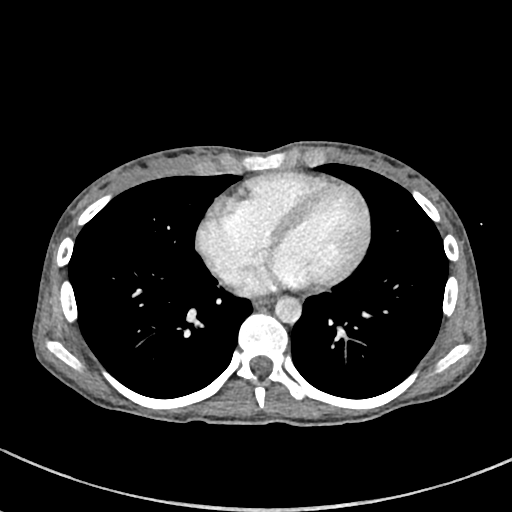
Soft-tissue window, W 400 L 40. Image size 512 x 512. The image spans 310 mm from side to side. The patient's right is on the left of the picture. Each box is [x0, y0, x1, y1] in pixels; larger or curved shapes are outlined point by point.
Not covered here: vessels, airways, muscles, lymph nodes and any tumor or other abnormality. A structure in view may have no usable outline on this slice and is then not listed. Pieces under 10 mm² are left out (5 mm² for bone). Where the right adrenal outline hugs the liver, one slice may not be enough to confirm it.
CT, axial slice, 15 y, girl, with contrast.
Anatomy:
[{"structure": "vertebral canal", "location": ["[251, 356, 271, 377]"]},
{"structure": "right lung", "location": ["outline 225,174 235,176 237,180 218,193 203,212 195,228 193,249 216,280 217,289 247,300 251,312 239,324 227,366 204,387 176,397 143,395 119,381 102,364 82,334 68,270 76,239 111,200 131,188 175,176 with a hole 137,287 144,292 132,298 131,293 with a hole 192,306 198,310 197,317 206,327 198,330 193,327 192,334 185,338 176,328 188,324 185,313"]},
{"structure": "left lung", "location": ["outline 326,164 363,168 404,188 433,223 447,259 441,321 432,344 404,379 382,393 359,399 341,397 315,387 304,378 292,359 292,329 302,315 306,300 330,294 333,288 351,277 363,263 372,240 372,215 365,197 351,183 322,171 320,168 with a hole 363,309 373,317 363,318 360,315 with a hole 345,321 348,323 344,328 347,334 366,345 349,340 348,356 344,361 343,341 337,342 332,350 329,346 335,326"]},
{"structure": "heart", "location": ["outline 270,170 324,174 352,187 362,197 369,218 368,244 359,262 340,281 316,291 278,290 243,297 228,289 198,252 198,229 214,201 245,177"]},
{"structure": "esophagus", "location": ["[253, 297, 275, 308]"]},
{"structure": "right breast", "location": ["outline 183,154 194,154 197,156 197,159 186,166 158,171 128,181 96,198 75,215 71,214 75,205 91,187 118,168 141,158 151,156 167,157"]},
{"structure": "left breast", "location": ["outline 382,161 391,163 402,168 423,180 435,191 439,199 437,201 434,201 414,187 387,173 379,166 380,162"]},
{"structure": "bone", "location": ["outline 48,342 59,343 77,360 79,366 73,367 66,363 49,349 47,345", "[57, 238, 72, 265]", "[60, 282, 76, 321]", "outline 105,196 109,196 107,202 86,222 82,224 78,223 79,217 82,213 93,203", "outline 255,314 269,316 279,323 287,338 281,353 283,358 289,357 304,380 321,392 339,398 363,400 390,391 413,374 416,374 415,378 400,394 384,404 372,408 346,408 305,394 297,399 285,384 270,379 273,362 267,355 259,354 248,362 254,379 238,375 242,367 240,360 210,396 176,408 157,409 143,406 126,397 104,375 105,372 129,390 148,398 167,400 197,392 208,386 229,366 235,352 241,354 244,351 239,343 240,329", "[246, 154, 282, 169]", "[255, 387, 265, 407]", "outline 414,192 418,192 421,194 437,210 439,215 439,219 437,221 431,218 415,199", "outline 459,345 468,346 467,352 453,363 438,371 437,370 439,369 439,362 456,346", "[443, 277, 458, 315]", "[444, 235, 458, 260]"]},
{"structure": "body surface (skin)", "location": ["outline 306,140 344,142 387,154 430,181 458,215 469,240 477,272 486,345 478,365 456,388 436,399 355,423 312,427 181,423 102,407 70,388 40,362 33,346 32,327 44,258 59,219 86,187 126,162 161,150 224,146 264,151"]}]